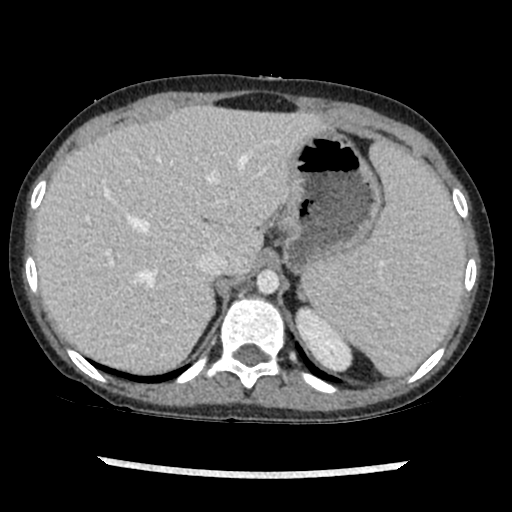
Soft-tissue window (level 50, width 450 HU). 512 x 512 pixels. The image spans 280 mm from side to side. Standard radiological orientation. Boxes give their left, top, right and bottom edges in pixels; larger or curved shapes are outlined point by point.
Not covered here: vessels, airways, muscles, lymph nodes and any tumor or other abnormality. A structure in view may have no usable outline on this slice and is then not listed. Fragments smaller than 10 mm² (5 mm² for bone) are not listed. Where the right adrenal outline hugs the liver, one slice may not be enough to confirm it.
Axial CT image, boy, 9 years old, contrast-enhanced.
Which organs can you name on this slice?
Liver, right lung, right adrenal gland, spinal canal, esophagus, stomach, left adrenal gland, left kidney, spleen and left lung.
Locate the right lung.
At left=132, top=372, right=176, bottom=380.
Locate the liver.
Outline (188, 106) (305, 113) (320, 116) (330, 126) (307, 137) (292, 151) (287, 162) (287, 186) (283, 198) (269, 217) (257, 226) (262, 237) (252, 267) (242, 273) (222, 273) (209, 280) (211, 308) (201, 331) (183, 358) (162, 371) (133, 373) (89, 356) (73, 345) (52, 320) (42, 296) (36, 261) (39, 210) (55, 170) (72, 153) (112, 130) (153, 120).
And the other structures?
- Right adrenal gland: left=211, top=290, right=216, bottom=315
- Spinal canal: left=235, top=344, right=264, bottom=366
- Esophagus: left=277, top=213, right=291, bottom=231
- Stomach: outline (328, 129) (346, 135) (363, 156) (381, 187) (381, 204) (371, 229) (361, 241) (317, 259) (294, 273) (283, 258) (284, 241) (292, 230) (290, 216) (285, 211) (289, 194) (288, 164) (299, 144)
- Left adrenal gland: left=296, top=282, right=305, bottom=301
- Left kidney: outline (303, 306) (317, 313) (348, 345) (352, 357) (350, 365) (346, 369) (333, 371) (326, 368) (309, 350) (296, 326) (296, 315) (298, 310)
- Spleen: outline (377, 139) (402, 146) (437, 176) (459, 218) (466, 252) (463, 295) (449, 329) (427, 357) (397, 377) (382, 375) (371, 358) (350, 343) (311, 304) (300, 280) (300, 273) (307, 266) (359, 244) (372, 231) (385, 201) (382, 180) (369, 155) (370, 147)
- Left lung: left=307, top=362, right=324, bottom=376
- Bones: left=25, top=258, right=37, bottom=291; left=31, top=181, right=45, bottom=208; outline (69, 350) (78, 353) (98, 372) (104, 379) (104, 381) (93, 378) (82, 371) (73, 362) (68, 353); left=177, top=359, right=205, bottom=383; outline (241, 300) (260, 300) (271, 305) (282, 322) (282, 344) (275, 355) (277, 372) (272, 375) (260, 375) (250, 387) (245, 386) (239, 376) (229, 370) (217, 370) (210, 376) (207, 373) (223, 355) (221, 336) (225, 317) (231, 307) with a hole (245, 342) (257, 344) (272, 359) (253, 367) (247, 367) (235, 360) (231, 353); left=303, top=374, right=335, bottom=393; outline (439, 349) (443, 349) (443, 353) (437, 363) (422, 376) (413, 381) (409, 381) (409, 379) (418, 370) (420, 366); left=453, top=189, right=467, bottom=217; left=465, top=259, right=476, bottom=289
- Skin surface: outline (194, 74) (310, 79) (375, 92) (417, 112) (453, 150) (473, 181) (485, 208) (493, 244) (493, 281) (485, 313) (469, 346) (428, 393) (391, 413) (339, 423) (179, 419) (147, 415) (114, 405) (63, 374) (44, 353) (20, 311) (10, 278) (10, 228) (24, 178) (60, 130) (96, 100) (140, 82)